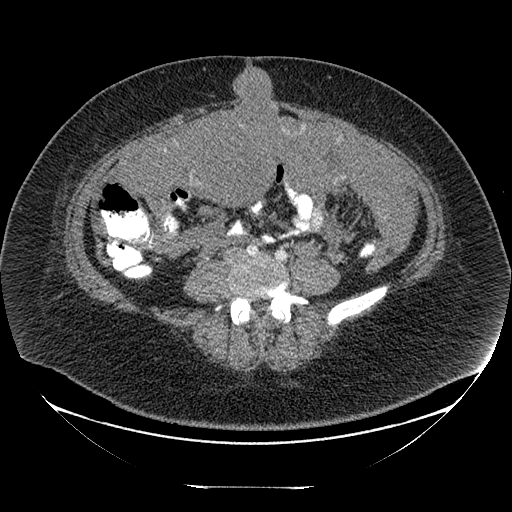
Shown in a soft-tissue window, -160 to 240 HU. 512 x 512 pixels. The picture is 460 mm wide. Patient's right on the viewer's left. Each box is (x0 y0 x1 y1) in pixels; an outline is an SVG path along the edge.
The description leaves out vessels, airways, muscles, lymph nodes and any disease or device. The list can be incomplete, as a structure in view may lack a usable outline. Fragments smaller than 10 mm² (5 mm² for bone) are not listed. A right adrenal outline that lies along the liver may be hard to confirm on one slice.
CT, axial slice, girl aged 15, with intravenous contrast.
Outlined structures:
- Small bowel: outline M175 185H179L188 189L191 192V198L187 203V210L185 212H182L178 207L174 208L172 211V216L177 223V230L172 236H165L162 233V213L166 203L165 195L167 191L172 186Z; outline M237 218H240L245 224L249 232L248 235L229 236L225 234L227 229Z; outline M260 198H266L267 205L259 213L255 215L251 216L247 214V206Z; outline M277 162H280L285 166L286 179L289 185L296 192L309 195L320 205L323 214V222L321 227L314 232L288 237L263 246L257 242L259 237L269 231H280L290 226L292 224V215L296 211V208L286 197L284 189L273 181Z
- Large bowel: outline M117 180L136 196L155 227L152 244L145 246L140 253L143 261L154 268L152 274L145 280L124 278L121 272L113 267L112 260L105 250L107 228L96 208V201L102 186Z; outline M369 240H378L382 242L383 248L376 255L368 259H364L359 256V252L363 244Z
- Bone: outline M237 298L247 300L250 306L249 318L246 321H241L237 324L233 321L231 316V304Z; outline M282 283H285V292L291 296L301 297L307 302L291 303L290 318L287 322L283 318H277L272 314V310L270 308L272 297L264 289H274Z; outline M383 287L386 289L384 295L368 307L361 310L358 313L343 318L337 323L333 324L329 322L328 315L335 306Z
- Body surface (skin): outline M221 55L293 56L351 68L411 98L449 134L487 198L511 263V287L502 325L488 362L475 378L449 385L360 421L305 431L237 432L184 427L131 413L53 371L30 363L21 355L3 300L0 247L15 197L44 147L83 104L108 86L166 62Z